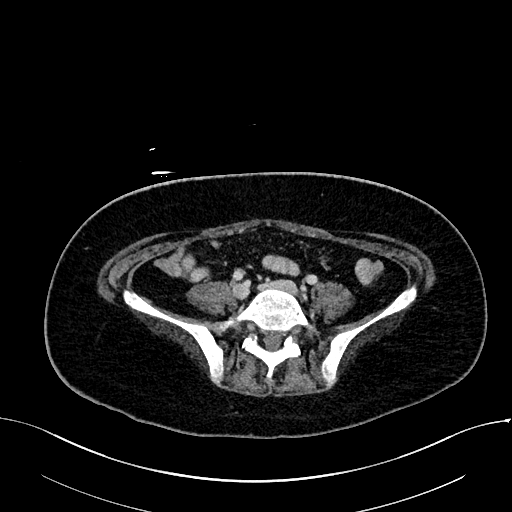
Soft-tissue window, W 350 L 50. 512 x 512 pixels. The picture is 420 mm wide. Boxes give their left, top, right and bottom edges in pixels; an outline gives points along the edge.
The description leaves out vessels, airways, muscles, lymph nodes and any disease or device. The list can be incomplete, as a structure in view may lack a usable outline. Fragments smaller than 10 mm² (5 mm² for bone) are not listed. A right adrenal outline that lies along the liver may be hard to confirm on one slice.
CT, axial slice, 15 y, male, contrast given.
Outlined structures:
| Label | Position |
|---|---|
| Small bowel | outline (181, 246) (184, 246) (187, 252) (195, 255) (197, 263) (199, 265) (209, 268) (211, 270) (211, 273) (208, 277) (197, 282) (192, 282) (182, 277) (174, 277) (153, 264) (153, 260) (157, 258) (169, 258); area 7.8 cm² |
| Large bowel | left=209, top=240, right=220, bottom=248; left=262, top=253, right=300, bottom=276; left=354, top=259, right=383, bottom=285; area 8.8 cm² |
| Bone | outline (125, 292) (136, 295) (159, 312) (175, 320) (179, 320) (188, 324) (204, 326) (213, 337) (216, 345) (221, 350) (221, 364) (223, 367) (221, 375) (217, 378) (212, 376) (208, 360) (192, 334) (186, 329) (169, 320) (134, 308) (126, 302) (124, 297); left=238, top=289, right=307, bottom=330; outline (248, 337) (251, 338) (253, 341) (255, 340) (256, 344) (267, 352) (276, 352) (281, 350) (284, 347) (284, 342) (286, 339) (291, 337) (292, 342) (295, 343) (299, 348) (299, 354) (296, 356) (287, 357) (276, 364) (272, 370) (271, 375) (268, 376) (268, 365) (261, 358) (248, 351) (242, 346) (244, 340); outline (412, 288) (414, 289) (415, 294) (404, 307) (387, 314) (367, 325) (348, 342) (337, 364) (335, 376) (331, 381) (326, 380) (322, 374) (322, 367) (325, 359) (330, 352) (332, 340) (338, 334) (353, 330) (372, 320) (390, 306) (401, 294) (409, 291) |
| Body surface (skin) | outline (257, 172) (306, 172) (361, 178) (406, 192) (440, 212) (471, 249) (485, 290) (485, 338) (469, 372) (440, 393) (384, 417) (321, 435) (281, 439) (196, 437) (177, 433) (135, 421) (73, 391) (58, 376) (48, 356) (44, 311) (52, 275) (74, 233) (105, 204) (142, 188) (178, 180) |